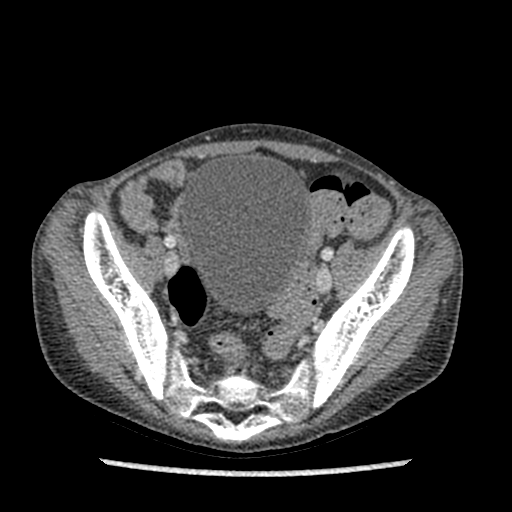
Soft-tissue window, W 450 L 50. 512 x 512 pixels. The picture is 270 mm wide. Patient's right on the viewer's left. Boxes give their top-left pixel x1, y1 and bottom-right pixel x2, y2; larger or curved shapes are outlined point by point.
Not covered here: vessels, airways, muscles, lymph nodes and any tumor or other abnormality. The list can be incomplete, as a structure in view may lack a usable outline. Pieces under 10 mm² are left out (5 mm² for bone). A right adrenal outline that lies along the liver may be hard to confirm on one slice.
Axial CT image, boy, 12 years old, IV contrast given.
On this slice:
| Organ or tissue | Where |
|---|---|
| Small intestine | outline [176, 157, 183, 161, 185, 167, 180, 193, 179, 223, 191, 255, 191, 260, 187, 263, 182, 261, 178, 244, 171, 233, 159, 229, 142, 234, 130, 227, 118, 210, 120, 199, 117, 191, 123, 184] |
| Large intestine | x1=165 y1=264 x2=208 y2=330; outline [325, 174, 335, 174, 366, 185, 389, 203, 389, 219, 379, 234, 366, 241, 347, 233, 324, 237, 314, 252, 313, 279, 319, 304, 309, 327, 296, 338, 285, 357, 273, 360, 261, 350, 263, 335, 272, 325, 265, 312, 288, 278, 304, 246, 310, 217, 310, 184] |
| Urinary bladder | outline [238, 155, 271, 158, 289, 166, 301, 179, 307, 197, 307, 221, 299, 253, 270, 301, 252, 312, 230, 309, 214, 296, 198, 267, 182, 220, 182, 197, 193, 172, 206, 162] |
| Rectum | x1=208 y1=332 x2=246 y2=364 |
| Skeleton | outline [92, 212, 101, 214, 105, 219, 121, 258, 155, 306, 164, 327, 167, 346, 161, 399, 152, 394, 126, 343, 127, 338, 117, 314, 88, 272, 83, 236, 86, 218]; outline [175, 351, 183, 357, 190, 380, 206, 391, 215, 382, 242, 376, 274, 394, 290, 382, 296, 369, 304, 362, 308, 373, 306, 402, 290, 421, 267, 427, 246, 439, 223, 439, 203, 422, 177, 417, 169, 412, 169, 365] with a hole [201, 400, 214, 400, 232, 411, 243, 411, 254, 405, 263, 409, 235, 427, 220, 414, 195, 414, 193, 408]; outline [404, 228, 408, 228, 413, 236, 413, 259, 402, 292, 371, 327, 361, 344, 362, 349, 356, 353, 357, 357, 347, 367, 339, 383, 321, 404, 314, 407, 318, 381, 314, 351, 321, 331, 370, 275, 395, 233] |
| Outer skin contour | outline [241, 123, 277, 124, 305, 130, 369, 160, 438, 208, 457, 238, 463, 267, 453, 346, 444, 368, 432, 381, 358, 425, 303, 445, 247, 455, 223, 453, 177, 441, 104, 411, 72, 392, 53, 374, 44, 358, 32, 300, 34, 239, 45, 216, 66, 191, 83, 182, 113, 174, 199, 132] |